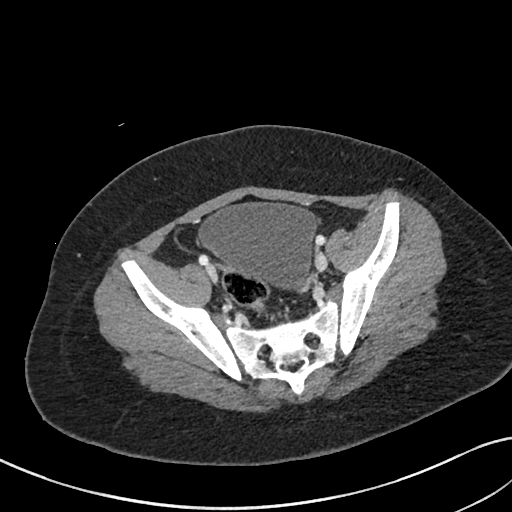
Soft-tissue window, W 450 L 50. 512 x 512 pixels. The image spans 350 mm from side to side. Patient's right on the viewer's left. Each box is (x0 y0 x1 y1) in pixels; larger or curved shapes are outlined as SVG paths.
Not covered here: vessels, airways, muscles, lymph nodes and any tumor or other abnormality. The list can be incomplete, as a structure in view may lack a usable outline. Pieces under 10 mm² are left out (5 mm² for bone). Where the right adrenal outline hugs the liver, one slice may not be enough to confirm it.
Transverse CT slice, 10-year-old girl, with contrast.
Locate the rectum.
At (251 299 264 312).
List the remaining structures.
- Urinary bladder: outline M252 201L290 204L316 214L319 224L313 237L308 276L300 289H285L246 273L224 261L199 240L200 225L219 209Z
- Large intestine: (221 270 270 308)
- Bones: outline M128 260H133L166 297L182 306L200 307L207 312L235 359L240 379L232 377L218 367L181 330L158 317L145 305L122 266Z; outline M329 301L337 306V335L333 359L306 376L300 393L295 392L284 379L254 377L246 370L226 333L229 327L238 325L243 330L261 331L283 324H293L307 320Z with a hole M310 332L320 339L316 349L309 348L303 342L304 336Z with a hole M264 344L272 351L268 359L260 360L257 351Z with a hole M300 359L304 363L294 372L279 367L282 363L292 365Z; outline M390 202L398 203L396 252L374 290L370 306L353 346L345 354L340 346L343 282L349 272L366 261L376 246L383 225L386 205Z
- Skin surface: outline M264 124L332 132L405 154L436 174L508 239L511 244V370L489 387L380 439L328 457L288 461L268 467L226 468L132 459L64 435L36 409L26 384L24 364L30 334L46 292L52 260L68 226L104 186L147 156L193 138Z